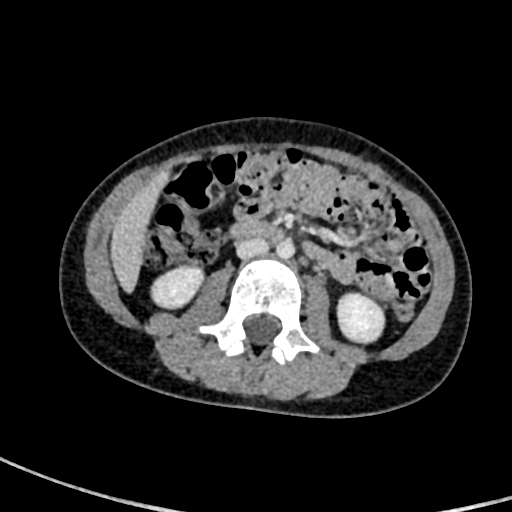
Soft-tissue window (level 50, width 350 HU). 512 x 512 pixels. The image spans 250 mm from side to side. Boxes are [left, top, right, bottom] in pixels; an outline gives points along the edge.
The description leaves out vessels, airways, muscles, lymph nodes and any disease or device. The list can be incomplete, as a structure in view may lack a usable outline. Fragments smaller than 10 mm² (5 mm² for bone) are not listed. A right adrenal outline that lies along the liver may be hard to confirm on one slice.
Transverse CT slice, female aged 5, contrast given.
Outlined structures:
| Label | Position |
|---|---|
| Liver | outline 164,169 168,173 145,225 135,284 132,291 127,292 122,287 112,262 112,233 121,212 130,199 |
| Duodenum | [229, 221, 284, 243] |
| Small intestine | outline 304,159 329,164 342,173 352,171 377,180 397,194 417,225 428,256 432,280 429,290 420,299 378,299 355,283 341,283 302,247 302,241 307,240 328,250 357,251 385,262 366,240 358,223 336,224 289,208 276,209 258,219 235,218 233,208 237,201 258,196 278,182 283,171 |
| Large intestine | outline 288,147 299,148 303,154 301,160 278,171 265,188 241,196 235,183 210,187 211,210 199,216 198,221 202,229 211,230 219,236 219,252 213,261 176,265 159,271 144,263 145,234 154,226 156,210 165,200 163,189 166,182 183,164 196,160 207,162 221,153 245,150 265,154; [391, 300, 415, 323] |
| Right kidney | [151, 266, 203, 309] |
| Left kidney | [337, 292, 383, 343] |
| Bones | outline 261,260 279,262 295,276 299,287 299,325 303,334 317,347 315,351 302,350 290,359 278,361 273,355 274,340 282,329 282,322 276,315 265,310 244,318 242,350 234,355 229,355 221,348 213,334 201,330 204,326 218,324 225,317 240,273 249,264 |
| Skin surface | outline 251,116 311,120 359,134 408,165 447,209 469,262 471,311 465,340 455,364 445,379 426,396 391,411 350,418 302,417 197,403 151,391 119,377 91,358 73,337 60,302 59,264 68,228 87,196 123,162 170,136 212,122 |